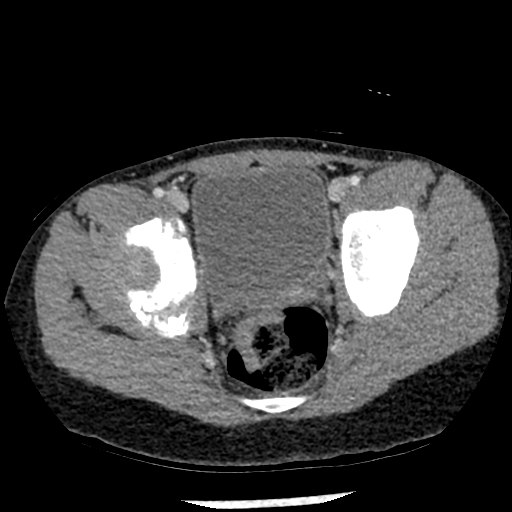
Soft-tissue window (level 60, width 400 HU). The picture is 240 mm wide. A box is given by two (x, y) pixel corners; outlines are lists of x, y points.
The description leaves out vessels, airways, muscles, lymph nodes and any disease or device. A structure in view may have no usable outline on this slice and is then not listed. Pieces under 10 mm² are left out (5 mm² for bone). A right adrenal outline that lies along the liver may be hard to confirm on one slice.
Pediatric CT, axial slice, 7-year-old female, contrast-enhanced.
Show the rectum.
Outline (288, 303) (313, 304) (325, 313) (331, 333) (327, 365) (322, 375) (306, 389) (286, 395) (258, 395) (225, 375) (221, 366) (224, 334) (228, 325) (244, 313); 18.7 cm².
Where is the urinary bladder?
Outline (260, 167) (304, 168) (318, 174) (331, 226) (328, 255) (318, 272) (296, 288) (271, 295) (212, 299) (205, 290) (199, 265) (192, 186) (205, 176); 35.1 cm².
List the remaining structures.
- Uterus and cervix: (274, 285)-(319, 303); 1.3 cm²
- Bones: outline (155, 218) (170, 224) (174, 234) (187, 241) (195, 269) (194, 289) (178, 303) (170, 303) (155, 313) (161, 320) (181, 314) (185, 316) (186, 330) (174, 336) (162, 334) (152, 322) (143, 324) (131, 309) (128, 296) (133, 290) (152, 290) (160, 279) (160, 269) (152, 252) (147, 247) (130, 244) (126, 240) (126, 234) (132, 227); (178, 223)-(182, 229); (247, 398)-(302, 411); outline (397, 206) (408, 209) (413, 215) (418, 236) (417, 250) (398, 302) (385, 313) (366, 315) (352, 301) (344, 282) (342, 226) (352, 213) (388, 210)
- Skin surface: outline (259, 136) (320, 138) (416, 154) (474, 181) (505, 210) (510, 216) (510, 302) (491, 353) (472, 390) (452, 418) (425, 439) (384, 451) (322, 461) (249, 467) (191, 465) (126, 451) (72, 430) (55, 413) (32, 378) (16, 343) (4, 303) (16, 263) (33, 232) (64, 199) (108, 172) (199, 144)